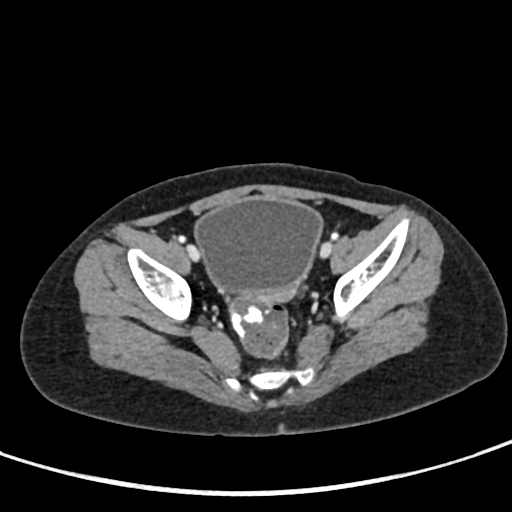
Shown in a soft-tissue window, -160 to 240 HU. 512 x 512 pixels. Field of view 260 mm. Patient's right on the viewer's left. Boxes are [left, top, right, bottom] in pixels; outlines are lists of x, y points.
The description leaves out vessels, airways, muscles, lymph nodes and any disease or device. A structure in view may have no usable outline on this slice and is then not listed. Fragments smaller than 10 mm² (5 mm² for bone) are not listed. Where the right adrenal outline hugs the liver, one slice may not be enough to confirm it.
Pediatric CT, axial slice, girl, 5 years old, contrast given.
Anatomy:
- Urinary bladder: outline 254,196 294,200 316,210 321,215 322,228 315,256 305,275 289,289 267,293 223,291 208,274 194,226 211,210
- Large intestine: outline 239,295 254,295 260,302 281,304 286,309 288,337 283,350 275,358 256,357 243,346 228,312 231,302
- Uterus and cervix: [258, 284, 299, 302]
- Skeleton: outline 131,249 141,250 147,256 175,272 186,282 190,291 191,302 189,313 184,319 178,320 164,313 146,296 138,285 128,261 128,252; [227, 379, 239, 389]; outline 308,369 311,369 312,374 310,380 305,384 303,384 295,375 291,375 288,377 278,387 271,388 262,388 252,382 251,380 254,376 267,372 304,372; outline 405,219 407,220 405,240 392,268 359,303 345,315 339,316 334,303 334,290 338,280 374,251 392,230
- Outer skin contour: outline 258,162 290,162 342,172 411,194 448,219 484,261 509,316 510,341 496,368 467,389 398,417 338,431 264,439 180,435 127,427 68,411 46,399 26,373 19,339 30,296 56,257 97,217 139,190 209,168